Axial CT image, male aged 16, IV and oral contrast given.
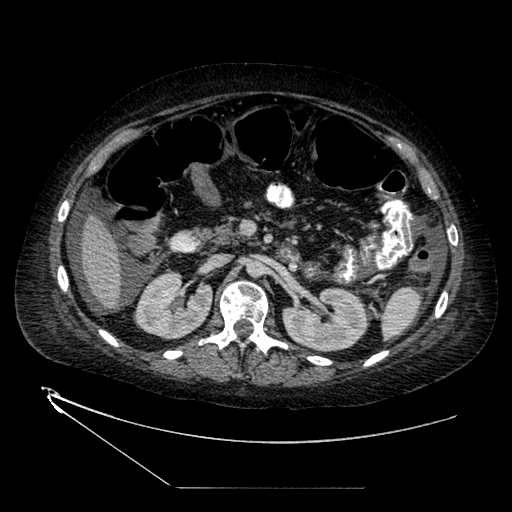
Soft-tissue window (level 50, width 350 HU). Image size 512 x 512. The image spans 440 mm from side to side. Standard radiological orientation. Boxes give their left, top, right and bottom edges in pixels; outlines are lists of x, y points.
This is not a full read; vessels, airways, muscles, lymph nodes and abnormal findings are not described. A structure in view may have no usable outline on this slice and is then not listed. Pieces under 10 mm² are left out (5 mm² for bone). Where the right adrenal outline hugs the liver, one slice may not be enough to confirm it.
Anatomy:
[{"structure": "liver", "location": ["outline (89, 215) (94, 216) (107, 229) (117, 249) (120, 267) (120, 295) (116, 306) (110, 310) (105, 309) (97, 302) (84, 274) (81, 239) (83, 225)"]},
{"structure": "large bowel", "location": ["outline (267, 103) (278, 104) (286, 110) (301, 108) (313, 120) (336, 113) (349, 117) (389, 150) (394, 167) (378, 183) (362, 190) (346, 192) (325, 187) (312, 174) (309, 131) (300, 129) (293, 139) (287, 161) (277, 171) (265, 173) (230, 153) (214, 166) (194, 164) (179, 180) (167, 183) (164, 186) (166, 202) (158, 215) (155, 242) (145, 255) (133, 253) (112, 220) (104, 185) (105, 175) (117, 156) (137, 138) (179, 118) (201, 114) (223, 124)", "left=409, top=246, right=434, bottom=274"]},
{"structure": "right kidney", "location": ["outline (169, 272) (176, 272) (181, 276) (179, 290) (169, 303) (171, 312) (180, 310) (202, 284) (210, 285) (212, 300) (206, 318) (195, 329) (180, 337) (161, 338) (138, 326) (135, 320) (135, 308) (146, 286) (157, 277)"]},
{"structure": "duodenum", "location": ["left=168, top=230, right=202, bottom=254", "left=276, top=245, right=300, bottom=261"]},
{"structure": "small bowel", "location": ["outline (197, 166) (204, 166) (207, 169) (223, 196) (224, 203) (222, 207) (215, 213) (210, 211) (201, 202) (190, 180) (189, 172) (192, 168)", "left=262, top=180, right=292, bottom=209", "outline (396, 168) (402, 169) (407, 175) (405, 200) (412, 221) (413, 238) (412, 247) (400, 263) (385, 273) (348, 284) (306, 277) (301, 271) (305, 260) (315, 260) (325, 267) (335, 262) (337, 251) (333, 240) (339, 239) (359, 247) (361, 238) (381, 225) (380, 199) (375, 190)"]},
{"structure": "pancreas", "location": ["left=197, top=222, right=245, bottom=248"]},
{"structure": "vertebral canal", "location": ["left=232, top=318, right=253, bottom=338"]},
{"structure": "left kidney", "location": ["outline (327, 287) (343, 288) (356, 295) (363, 304) (367, 324) (360, 338) (352, 345) (332, 351) (321, 351) (306, 347) (289, 336) (284, 325) (282, 311) (288, 306) (305, 308) (319, 314) (321, 320) (325, 322) (333, 312) (329, 305) (320, 300) (319, 295)"]},
{"structure": "spleen", "location": ["left=382, top=287, right=419, bottom=338"]},
{"structure": "bone", "location": ["left=57, top=266, right=68, bottom=291", "left=58, top=201, right=69, bottom=221", "outline (99, 330) (107, 332) (115, 339) (118, 344) (114, 346) (109, 343) (101, 336)", "left=164, top=350, right=182, bottom=360", "outline (240, 281) (250, 282) (261, 288) (265, 294) (268, 306) (263, 319) (263, 331) (272, 339) (287, 344) (287, 348) (273, 345) (264, 353) (250, 339) (254, 331) (254, 325) (243, 317) (233, 325) (233, 330) (236, 334) (235, 339) (221, 349) (213, 342) (198, 344) (200, 340) (206, 339) (212, 334) (218, 334) (224, 329) (220, 298) (227, 286)", "left=307, top=356, right=331, bottom=365", "outline (386, 350) (388, 354) (383, 358) (368, 366) (364, 365) (364, 363) (374, 354)", "left=435, top=292, right=447, bottom=317", "left=447, top=225, right=457, bottom=245"]},
{"structure": "body surface (skin)", "location": ["outline (222, 62) (298, 64) (341, 72) (390, 94) (428, 128) (477, 205) (491, 245) (497, 276) (497, 312) (493, 328) (481, 350) (466, 365) (420, 389) (367, 405) (233, 409) (203, 401) (162, 397) (123, 381) (61, 365) (44, 357) (28, 343) (18, 324) (14, 306) (16, 267) (36, 201) (61, 157) (91, 122) (136, 88) (179, 70)"]}]